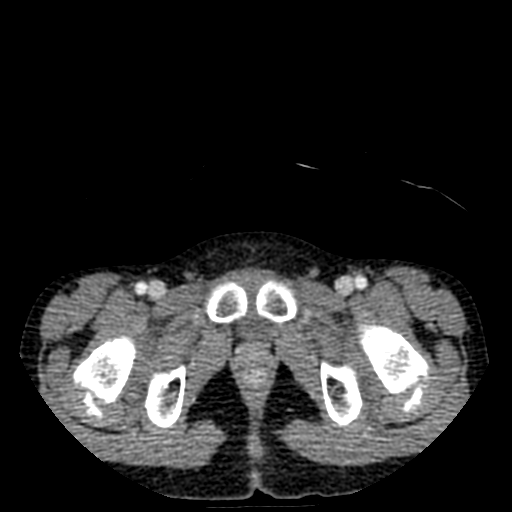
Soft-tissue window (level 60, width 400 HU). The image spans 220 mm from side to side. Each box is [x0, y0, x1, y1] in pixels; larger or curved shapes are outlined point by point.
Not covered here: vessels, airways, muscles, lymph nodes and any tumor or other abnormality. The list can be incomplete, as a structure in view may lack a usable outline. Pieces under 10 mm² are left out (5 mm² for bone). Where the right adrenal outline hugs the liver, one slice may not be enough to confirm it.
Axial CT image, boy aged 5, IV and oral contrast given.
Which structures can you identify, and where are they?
Right proximal femur at outline 119,336 129,337 134,344 134,355 128,375 123,386 110,403 106,403 97,397 96,392 90,389 88,391 101,415 88,415 86,413 88,408 82,402 87,390 74,381 74,372 97,347 108,339. Prostate at [236, 343, 276, 369]. Left proximal femur: outline 357,322 384,326 400,335 425,360 428,365 427,373 420,376 411,387 403,392 391,394 358,342 355,332; [403, 387, 422, 412]. Other bones: [145, 366, 185, 427]; [207, 283, 247, 322]; [256, 281, 296, 322]; [320, 362, 362, 425]. Skin surface: outline 248,231 288,234 345,256 406,260 432,266 456,278 476,306 485,338 486,359 469,396 424,448 393,471 359,489 340,495 301,499 251,497 235,501 204,501 167,495 123,474 86,447 55,414 28,371 21,348 24,326 38,296 56,279 87,268 155,262 208,238.